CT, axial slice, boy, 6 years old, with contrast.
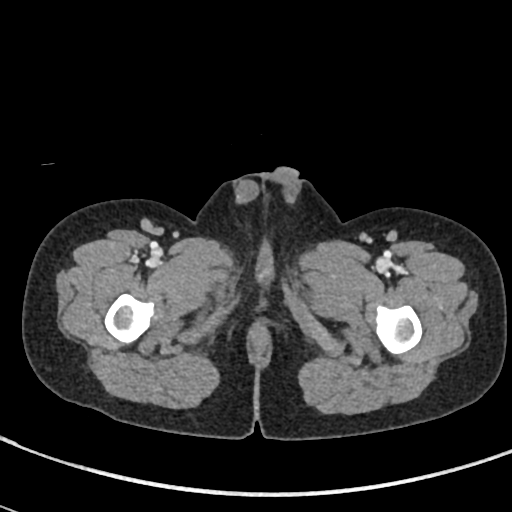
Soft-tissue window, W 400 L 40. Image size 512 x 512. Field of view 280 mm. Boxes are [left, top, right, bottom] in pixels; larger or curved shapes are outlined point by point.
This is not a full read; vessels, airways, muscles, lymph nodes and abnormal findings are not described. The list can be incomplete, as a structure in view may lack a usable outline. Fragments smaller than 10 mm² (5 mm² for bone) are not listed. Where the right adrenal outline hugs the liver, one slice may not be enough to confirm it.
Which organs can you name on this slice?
Gonads (testes), right proximal femur and left proximal femur.
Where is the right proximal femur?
Outline 124,294 128,294 144,304 151,304 153,306 147,327 140,334 129,341 123,341 116,337 108,329 105,323 105,318 108,311 117,299.
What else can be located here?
Gonads (testes): outline 245,179 254,181 258,186 258,192 251,200 244,203 237,203 235,201 235,188 241,180; [281, 183, 301, 203]
Left proximal femur: outline 378,306 389,310 396,310 403,306 409,306 419,321 421,330 419,340 405,351 399,353 390,351 378,335 378,323 376,318
Outer skin contour: outline 277,168 289,168 300,174 342,216 354,217 388,207 414,208 454,220 484,242 501,272 509,309 510,337 499,374 482,397 435,420 368,435 309,441 279,441 256,435 241,439 212,439 121,423 61,399 41,382 24,349 22,306 33,258 45,236 57,223 85,206 126,198 152,200 191,213 224,183